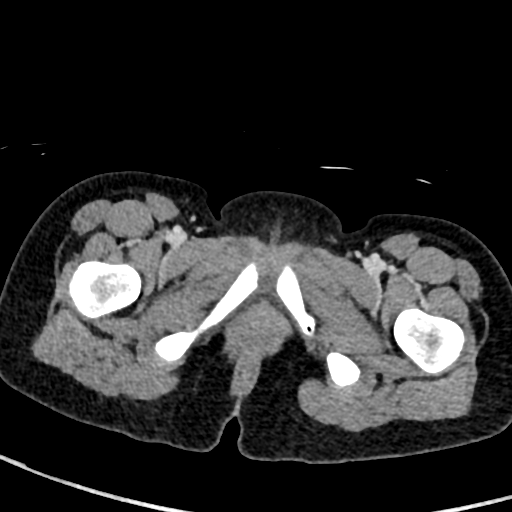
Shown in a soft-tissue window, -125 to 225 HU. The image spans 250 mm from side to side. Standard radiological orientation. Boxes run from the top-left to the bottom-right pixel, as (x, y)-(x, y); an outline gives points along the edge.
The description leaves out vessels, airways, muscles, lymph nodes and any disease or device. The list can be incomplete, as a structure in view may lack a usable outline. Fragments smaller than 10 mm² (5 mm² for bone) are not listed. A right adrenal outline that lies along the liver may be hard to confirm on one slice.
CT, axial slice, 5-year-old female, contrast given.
Anatomy:
- Upper right femur: outline (86, 262) (130, 266) (139, 277) (137, 297) (130, 303) (100, 315) (89, 316) (84, 314) (72, 297) (70, 285) (78, 267)
- Upper left femur: outline (408, 309) (418, 309) (428, 315) (445, 318) (460, 329) (462, 341) (459, 351) (453, 360) (442, 369) (437, 371) (424, 369) (396, 341) (394, 324) (398, 316)
- Remaining bones: outline (179, 332) (194, 332) (195, 336) (179, 357) (173, 360) (167, 360) (158, 353) (156, 350) (156, 345) (163, 338); outline (250, 265) (254, 266) (257, 274) (255, 287) (221, 319) (201, 329) (200, 328) (204, 321) (214, 310) (240, 274); outline (285, 268) (289, 268) (295, 276) (301, 294) (303, 309) (313, 320) (313, 325) (307, 331) (304, 331) (302, 329) (298, 321) (278, 293) (278, 279); outline (332, 353) (341, 354) (348, 358) (357, 367) (359, 374) (355, 381) (348, 385) (339, 385) (334, 381) (330, 374) (328, 366) (328, 356)
- Body surface (skin): outline (118, 171) (143, 171) (181, 178) (199, 186) (217, 203) (256, 191) (299, 194) (322, 203) (350, 226) (382, 214) (406, 213) (440, 218) (468, 230) (510, 274) (510, 429) (482, 441) (431, 453) (314, 467) (252, 459) (231, 437) (205, 451) (186, 451) (131, 439) (64, 417) (2, 384) (1, 280) (21, 243) (39, 215) (65, 190) (91, 176)